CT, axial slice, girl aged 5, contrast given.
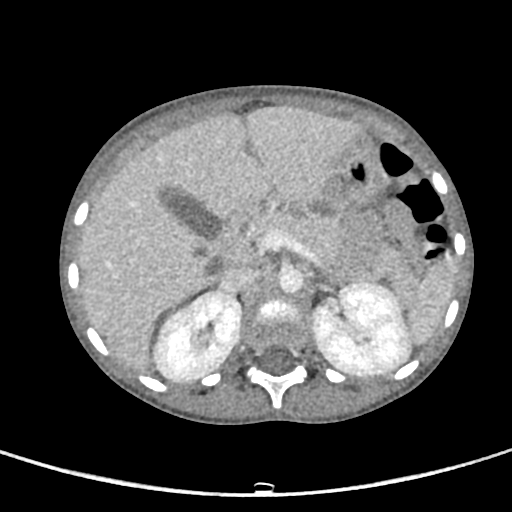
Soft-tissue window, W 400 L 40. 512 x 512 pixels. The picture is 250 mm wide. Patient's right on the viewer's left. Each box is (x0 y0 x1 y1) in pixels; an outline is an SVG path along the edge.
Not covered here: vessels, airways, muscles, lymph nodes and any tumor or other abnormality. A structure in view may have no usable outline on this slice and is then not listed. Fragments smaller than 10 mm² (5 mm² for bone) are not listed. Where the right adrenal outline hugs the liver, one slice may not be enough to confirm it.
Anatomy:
| Organ or tissue | Where |
|---|---|
| Liver | outline M269 107H298L319 112L350 122L359 132L337 157L321 191L302 204L253 200L224 214L177 179L163 178L153 184V200L161 211L180 229L209 246L201 267V273L209 284L159 312L149 337L151 370L148 373L134 371L108 347L92 322L84 300L80 246L96 201L123 168L164 136L210 118L242 116Z; 75.0 cm² |
| Right kidney | outline M212 291L227 292L239 302V338L225 361L212 372L189 383L171 381L160 372L154 359L153 345L160 326L178 309Z; 14.1 cm² |
| Gallbladder | outline M164 180H174L180 183L212 206L221 215L224 228L217 239L207 240L191 234L164 211L154 194L155 185Z; 5.9 cm² |
| Duodenum | (204 251 227 276); outline M251 202L255 204V215L241 228L235 231L232 230L231 219L233 215Z; 2.2 cm² |
| Pancreas | outline M267 214H280L311 219L330 227L339 236L337 256L333 259L323 258L278 227L269 228L256 240L248 238L245 232L249 224L256 218Z; outline M383 244L390 247L400 255L404 264L417 280L418 290L415 301L406 309H403L400 306L393 282L386 276H383L377 280L374 277L373 267L380 254Z; 8.9 cm² |
| Spinal canal | (262 346 291 374) |
| Left kidney | outline M353 282L379 284L393 295L397 303L411 352L407 360L392 371L377 375L342 371L322 354L316 344L312 323L314 309L323 304L332 312L339 313L342 309L340 291Z; 16.6 cm² |
| Stomach | outline M363 132L370 135L381 170L383 185L380 193L371 203L360 208L339 209L323 203L320 196L338 160L349 144Z; 7.6 cm² |
| Small intestine | outline M380 198L396 200L409 210L417 255L428 266L425 273L419 279L402 254L382 242L371 265L373 279L337 281L326 264L340 255L339 214L367 208Z; 11.9 cm² |
| Large intestine | outline M382 141L392 142L406 151L421 167L442 201L450 232V243L443 257L434 263H429L420 256L411 210L402 201L389 196L386 192L378 154V147Z; 10.3 cm² |
| Spleen | (408 260 453 345); 5.7 cm² |
| Bones | (68 265 77 286); (74 204 87 223); (88 329 106 353); (141 376 164 391); (203 374 219 385); outline M300 366L305 371L304 378L301 381L294 383L285 389L281 396V402L278 406L274 405L269 392L262 385L254 382L249 374V371L252 368H254L272 376H283Z; (261 302 289 316); (327 370 342 381); (396 361 417 378); (433 174 446 192); (446 302 457 324); (454 235 465 253) |
| Skin surface | outline M265 84L342 91L371 100L400 116L421 136L445 168L469 226L473 246L471 291L465 315L449 349L415 388L382 407L351 419L328 423L267 421L219 425L172 415L132 395L102 371L79 341L64 306L59 273L64 219L80 178L104 143L136 116L170 100L216 88Z |